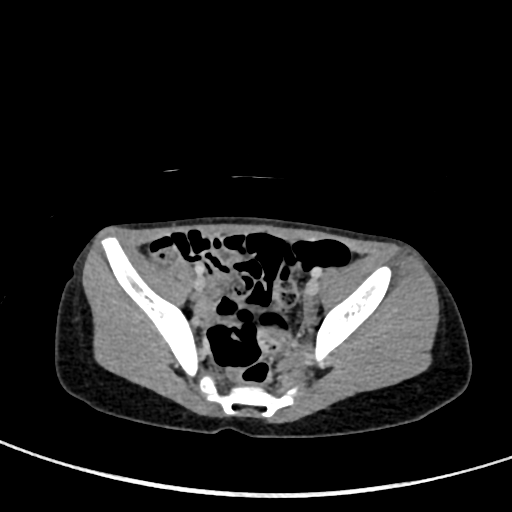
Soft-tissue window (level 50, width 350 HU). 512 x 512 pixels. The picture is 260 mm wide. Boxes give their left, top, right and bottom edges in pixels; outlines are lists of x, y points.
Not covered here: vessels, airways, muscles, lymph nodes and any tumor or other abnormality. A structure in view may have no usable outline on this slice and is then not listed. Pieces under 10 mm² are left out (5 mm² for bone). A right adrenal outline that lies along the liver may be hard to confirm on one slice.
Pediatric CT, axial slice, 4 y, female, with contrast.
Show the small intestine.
Outline (186, 229) (262, 230) (286, 240) (272, 283) (269, 305) (250, 321) (235, 324) (213, 321) (206, 324) (198, 320) (194, 308) (206, 289) (205, 267) (201, 261) (192, 263) (185, 260) (170, 235) (173, 231).
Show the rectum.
Outline (260, 360) (264, 360) (269, 364) (271, 369) (272, 380) (269, 383) (262, 385) (245, 384) (242, 380) (241, 373) (246, 368) (252, 366).
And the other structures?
- Large intestine: outline (162, 236) (169, 236) (179, 253) (179, 257) (170, 263) (157, 262) (151, 259) (146, 252) (147, 245) (151, 241); outline (323, 238) (344, 243) (351, 252) (352, 260) (342, 267) (313, 267) (303, 286) (301, 321) (288, 347) (274, 356) (262, 355) (242, 368) (238, 379) (228, 379) (210, 353) (206, 329) (215, 323) (233, 326) (257, 318) (272, 302) (274, 283) (286, 244) (291, 240)
- Skeleton: outline (107, 238) (116, 239) (143, 282) (155, 294) (174, 305) (185, 318) (196, 352) (197, 367) (194, 374) (189, 374) (183, 368) (153, 321) (119, 283) (102, 244) (102, 241); outline (205, 377) (208, 377) (211, 380) (216, 394) (221, 398) (229, 396) (236, 388) (259, 389) (276, 399) (279, 399) (286, 395) (292, 389) (295, 391) (290, 395) (292, 402) (288, 405) (279, 407) (270, 416) (263, 415) (268, 409) (265, 405) (240, 402) (234, 402) (231, 404) (231, 409) (234, 412) (229, 414) (224, 411) (223, 406) (218, 401) (208, 399) (209, 395) (202, 390) (201, 381); outline (381, 267) (389, 269) (390, 277) (385, 293) (377, 306) (345, 339) (318, 360) (315, 351) (317, 334) (325, 317)
- Outer skin contour: outline (219, 216) (302, 222) (385, 236) (411, 246) (438, 274) (459, 310) (471, 355) (471, 373) (463, 391) (444, 407) (412, 423) (314, 439) (263, 439) (230, 432) (193, 433) (164, 429) (108, 415) (69, 394) (56, 373) (55, 325) (62, 292) (76, 259) (88, 241) (100, 230) (115, 224) (180, 222)